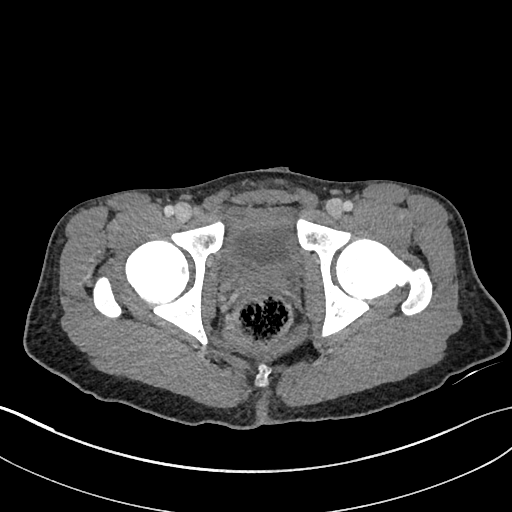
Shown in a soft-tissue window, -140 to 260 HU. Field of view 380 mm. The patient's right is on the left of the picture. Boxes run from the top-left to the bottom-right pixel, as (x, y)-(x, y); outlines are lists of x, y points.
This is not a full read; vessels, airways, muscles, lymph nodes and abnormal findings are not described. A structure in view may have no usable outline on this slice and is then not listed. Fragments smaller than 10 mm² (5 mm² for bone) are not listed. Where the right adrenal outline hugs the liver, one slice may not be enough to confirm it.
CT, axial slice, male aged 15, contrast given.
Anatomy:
- Right femoral head: (93, 277)-(121, 317); outline (149, 241) (166, 241) (172, 244) (187, 261) (188, 280) (185, 287) (176, 297) (163, 303) (145, 301) (129, 283) (125, 274) (127, 258) (137, 247)
- Rectum: outline (260, 294) (284, 298) (291, 306) (293, 316) (287, 332) (276, 343) (262, 349) (249, 349) (232, 341) (226, 331) (224, 318) (229, 308) (236, 301) (246, 296)
- Urinary bladder: outline (272, 219) (290, 219) (293, 221) (295, 235) (293, 262) (288, 266) (267, 267) (244, 265) (232, 261) (226, 251) (226, 237) (230, 224) (235, 220)
- Left femoral head: outline (361, 239) (370, 239) (382, 244) (412, 271) (419, 268) (425, 270) (431, 284) (431, 298) (423, 309) (410, 315) (402, 311) (401, 306) (410, 292) (411, 285) (408, 282) (400, 287) (396, 285) (373, 298) (355, 297) (343, 289) (336, 276) (337, 259) (349, 244)
- Other bones: outline (216, 222) (220, 222) (224, 229) (221, 246) (205, 259) (200, 299) (201, 324) (207, 340) (203, 344) (180, 327) (160, 317) (153, 309) (158, 304) (178, 299) (193, 287) (195, 281) (194, 260) (187, 250) (174, 242) (171, 238) (172, 234) (208, 226); (254, 364)-(269, 385); outline (300, 219) (350, 234) (349, 239) (332, 256) (330, 262) (331, 281) (350, 296) (362, 299) (368, 305) (368, 309) (361, 315) (340, 330) (326, 336) (322, 335) (325, 319) (325, 294) (320, 258) (315, 250) (306, 250) (301, 246) (297, 234) (297, 223)
- Skin surface: outline (266, 168) (287, 168) (336, 182) (403, 182) (432, 190) (447, 199) (463, 221) (471, 259) (480, 281) (510, 322) (510, 347) (495, 359) (450, 379) (433, 391) (375, 413) (349, 419) (296, 421) (245, 430) (213, 423) (184, 425) (122, 403) (102, 401) (46, 369) (29, 355) (24, 346) (26, 317) (38, 285) (48, 242) (54, 228) (68, 211) (87, 200) (126, 190) (185, 188) (229, 174)